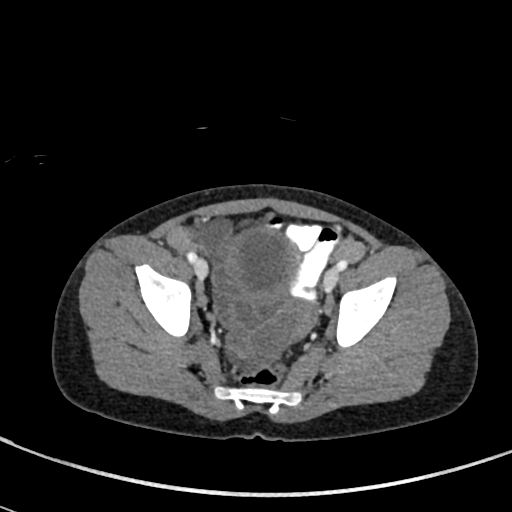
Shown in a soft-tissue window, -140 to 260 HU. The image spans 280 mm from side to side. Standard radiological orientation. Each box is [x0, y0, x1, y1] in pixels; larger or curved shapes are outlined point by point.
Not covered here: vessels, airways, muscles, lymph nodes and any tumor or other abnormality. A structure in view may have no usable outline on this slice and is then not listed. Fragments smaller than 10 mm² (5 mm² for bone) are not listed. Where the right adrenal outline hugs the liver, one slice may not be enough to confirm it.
Axial CT, 6 y, male, with contrast.
Structures:
Large bowel: [186, 224, 207, 236]
Small bowel: outline 269,211 295,223 330,226 337,223 343,227 343,234 316,283 316,295 321,305 316,324 302,339 288,345 278,360 265,361 251,371 241,372 226,356 226,330 212,309 212,257 196,238 208,231 206,223 210,220 218,216 230,219 235,231 228,250 231,276 250,296 270,294 278,290 288,277 292,257 290,238 267,225 236,229 240,219 257,219; area 34.5 cm²
Bladder: outline 254,226 276,230 285,235 290,242 289,266 283,283 275,290 260,295 253,295 244,290 230,268 230,249 235,237 243,229; area 10.3 cm²
Rectum: outline 264,363 279,363 285,366 286,371 282,376 280,383 276,387 266,388 260,386 243,386 239,384 237,380 239,374 252,372; area 2.7 cm²
Bone: outline 144,264 147,264 160,275 183,282 189,288 189,322 187,330 183,335 174,336 167,332 158,323 145,304 135,269 137,266; outline 225,387 237,390 264,389 274,392 284,392 292,394 297,393 300,395 300,399 294,405 289,405 282,402 279,403 277,405 277,411 272,413 270,411 270,408 274,404 273,401 258,402 240,398 239,401 243,406 240,409 232,398 220,399 217,397 216,388; outline 387,277 395,278 395,285 385,311 375,324 354,344 345,347 341,346 337,340 337,323 340,302 343,296 350,291 365,288
Body surface (skin): outline 234,184 278,184 323,192 374,214 413,238 455,284 473,320 478,364 475,381 466,399 447,415 422,424 359,437 307,442 186,437 118,423 72,403 56,383 51,342 58,300 78,261 110,228 146,208 189,192